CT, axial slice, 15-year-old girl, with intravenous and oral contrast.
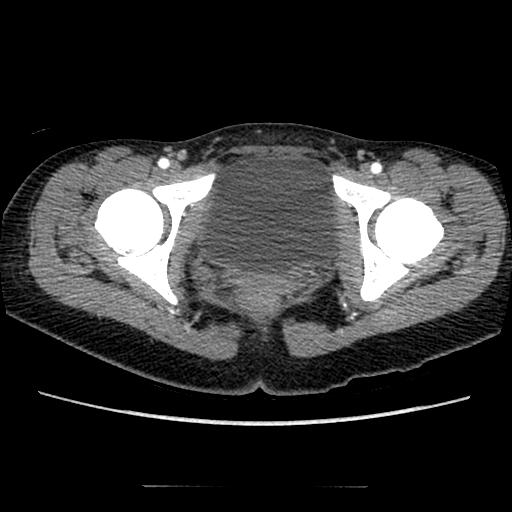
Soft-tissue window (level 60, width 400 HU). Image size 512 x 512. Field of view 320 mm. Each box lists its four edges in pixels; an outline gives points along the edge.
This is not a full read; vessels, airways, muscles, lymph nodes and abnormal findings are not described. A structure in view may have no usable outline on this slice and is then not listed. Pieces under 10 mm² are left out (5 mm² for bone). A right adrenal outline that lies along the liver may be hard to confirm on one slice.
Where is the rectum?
At left=236, top=291, right=281, bottom=321; area 4.2 cm².
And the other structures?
Upper right femur: outline (125, 189) (138, 190) (148, 195) (157, 204) (162, 215) (162, 229) (158, 240) (148, 250) (137, 255) (125, 255) (114, 249) (102, 238) (95, 226) (95, 219) (103, 201) (115, 192); area 13.6 cm²
Bladder: outline (259, 154) (310, 157) (324, 165) (331, 179) (335, 201) (338, 227) (338, 252) (335, 256) (310, 263) (282, 277) (244, 273) (229, 267) (217, 270) (200, 259) (198, 246) (202, 226) (221, 169) (237, 158); area 55.9 cm²
Upper left femur: outline (401, 199) (411, 199) (425, 204) (444, 228) (442, 237) (432, 250) (419, 261) (402, 262) (394, 259) (383, 251) (376, 239) (375, 226) (380, 214) (389, 204); area 12.9 cm²
Remaining bones: outline (209, 174) (213, 176) (213, 180) (207, 193) (199, 200) (188, 203) (180, 215) (166, 269) (169, 287) (176, 299) (175, 303) (171, 303) (147, 283) (122, 267) (118, 263) (118, 257) (121, 254) (125, 256) (143, 254) (158, 242) (162, 244) (167, 239) (172, 226) (170, 212) (165, 204) (159, 201) (157, 203) (151, 196) (154, 188) (194, 180); outline (335, 176) (377, 188) (390, 195) (391, 201) (383, 209) (379, 207) (372, 212) (367, 222) (367, 234) (369, 240) (376, 243) (385, 254) (401, 262) (407, 272) (372, 301) (363, 299) (360, 294) (364, 277) (364, 259) (360, 248) (358, 214) (351, 204) (337, 194) (333, 182)
Body surface (skin): outline (249, 122) (306, 124) (368, 140) (428, 142) (471, 154) (490, 164) (497, 174) (510, 213) (510, 297) (497, 333) (481, 345) (447, 355) (415, 370) (356, 379) (325, 393) (215, 395) (171, 387) (124, 371) (21, 323) (9, 313) (1, 297) (1, 215) (22, 182) (42, 162) (61, 150) (87, 142) (119, 138) (173, 142)